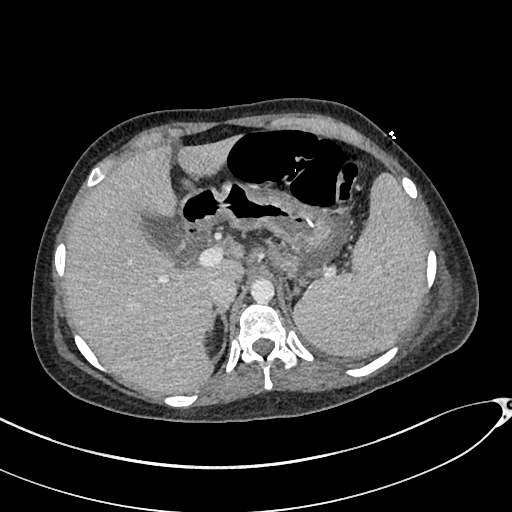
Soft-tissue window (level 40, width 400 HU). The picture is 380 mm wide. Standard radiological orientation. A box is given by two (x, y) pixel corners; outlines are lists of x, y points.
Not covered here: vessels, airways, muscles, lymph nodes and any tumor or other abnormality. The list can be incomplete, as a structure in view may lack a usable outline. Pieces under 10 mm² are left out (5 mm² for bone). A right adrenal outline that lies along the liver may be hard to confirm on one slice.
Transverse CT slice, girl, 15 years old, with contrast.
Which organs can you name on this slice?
Spinal canal, liver, gallbladder, spleen, stomach, duodenum, large intestine, right adrenal gland and left adrenal gland.
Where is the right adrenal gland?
Outline (215, 307) (220, 309) (224, 313) (227, 321) (228, 331) (223, 351) (214, 364) (211, 361) (211, 359) (220, 350) (224, 342) (224, 323) (219, 314) (215, 316) (212, 332) (209, 331) (210, 321); about 2.2 cm² on this slice.
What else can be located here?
Spinal canal: (253, 338)-(273, 355)
Liver: outline (163, 145) (171, 149) (168, 177) (177, 199) (176, 208) (172, 216) (153, 212) (142, 214) (138, 225) (144, 240) (168, 262) (185, 272) (198, 269) (199, 255) (203, 250) (221, 240) (232, 240) (241, 248) (243, 269) (228, 307) (224, 310) (215, 304) (211, 308) (207, 329) (202, 336) (202, 344) (211, 363) (209, 374) (192, 392) (177, 395) (140, 389) (101, 364) (76, 329) (63, 279) (68, 234) (87, 197) (122, 162); outline (239, 134) (242, 135) (229, 148) (221, 166) (214, 173) (198, 179) (194, 189) (187, 190) (182, 184) (185, 172) (179, 165) (176, 158) (178, 150) (184, 146) (197, 146) (215, 143); about 154.4 cm² on this slice
Gallbladder: outline (146, 215) (164, 216) (173, 220) (180, 226) (195, 253) (197, 259) (197, 267) (195, 269) (187, 270) (177, 266) (147, 241) (141, 227) (141, 220); about 10.3 cm² on this slice
Spleen: outline (384, 171) (400, 184) (423, 236) (426, 249) (423, 293) (413, 317) (390, 343) (364, 355) (332, 355) (305, 339) (294, 322) (293, 311) (316, 278) (352, 270) (353, 248) (370, 215) (370, 189) (375, 178); about 76.9 cm² on this slice
Stomach: outline (225, 181) (238, 182) (282, 196) (325, 216) (333, 228) (330, 239) (319, 247) (305, 248) (285, 241) (265, 227) (242, 232) (226, 220) (210, 227) (199, 227) (181, 218) (178, 208) (182, 200) (202, 188); about 32.6 cm² on this slice
Duodenum: (183, 224)-(208, 238); about 1.3 cm² on this slice
Large intestine: outline (268, 129) (310, 131) (347, 147) (361, 169) (350, 204) (342, 209) (320, 209) (277, 189) (230, 177) (225, 165) (232, 146) (248, 132); about 44.0 cm² on this slice
Left adrenal gland: (284, 281)-(291, 313)
Skeleton: (55, 244)-(65, 275); outline (76, 336) (79, 336) (85, 342) (95, 356) (97, 362) (103, 369) (100, 369) (93, 365) (83, 355) (76, 344); (88, 168)-(103, 185); (165, 395)-(196, 406); outline (252, 305) (266, 305) (273, 309) (285, 330) (285, 338) (287, 339) (288, 334) (292, 331) (313, 358) (307, 360) (295, 354) (295, 363) (289, 367) (286, 367) (286, 363) (279, 357) (269, 360) (267, 357) (275, 347) (275, 343) (268, 337) (260, 336) (252, 343) (252, 349) (261, 356) (262, 360) (245, 361) (242, 358) (244, 350) (240, 347) (235, 365) (230, 371) (227, 371) (226, 366) (231, 343) (234, 340) (240, 343) (238, 339) (240, 316) (246, 308); (264, 366)-(272, 389); outline (393, 348) (396, 348) (394, 355) (386, 363) (372, 372) (362, 376) (354, 376) (347, 372) (348, 370) (358, 369) (367, 365); (402, 178)-(416, 197); (427, 251)-(436, 286)
Outer skin contour: outline (281, 98) (328, 100) (352, 108) (390, 135) (427, 176) (461, 235) (475, 274) (479, 302) (477, 317) (468, 337) (454, 351) (399, 381) (337, 407) (298, 417) (213, 424) (160, 421) (109, 411) (69, 393) (48, 374) (38, 358) (32, 338) (30, 310) (40, 242) (54, 204) (77, 161) (104, 133) (142, 114) (186, 108) (221, 108)